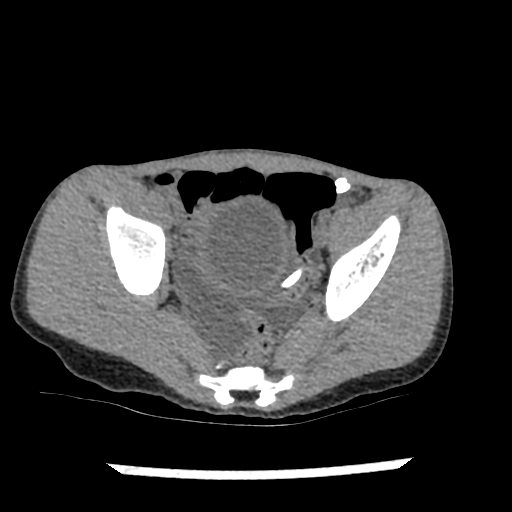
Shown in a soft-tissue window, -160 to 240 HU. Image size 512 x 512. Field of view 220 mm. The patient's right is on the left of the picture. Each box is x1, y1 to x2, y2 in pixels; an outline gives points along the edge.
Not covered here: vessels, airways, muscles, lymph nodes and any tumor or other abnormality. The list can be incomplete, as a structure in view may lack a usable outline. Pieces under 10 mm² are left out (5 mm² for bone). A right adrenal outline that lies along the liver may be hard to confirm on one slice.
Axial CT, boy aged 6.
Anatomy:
| Structure | Location |
|---|---|
| Small intestine | outline [240, 165, 264, 173, 261, 193, 235, 199, 216, 209, 203, 229, 197, 257, 181, 251, 172, 208, 163, 196, 146, 184, 145, 178, 156, 172, 174, 169, 217, 171] |
| Large intestine | outline [294, 170, 331, 177, 334, 181, 336, 202, 313, 216, 314, 244, 310, 255, 313, 276, 306, 292, 291, 305, 271, 307, 267, 304, 271, 295, 295, 285, 302, 277, 303, 270, 292, 252, 286, 221, 276, 206, 262, 197, 262, 192, 269, 173]; x1=348 y1=187 x2=365 y2=200 |
| Urinary bladder | outline [244, 198, 262, 200, 279, 214, 285, 226, 288, 253, 284, 271, 271, 288, 252, 297, 239, 298, 223, 293, 207, 281, 201, 268, 200, 245, 212, 217, 228, 204] |
| Rectum | x1=236 y1=310 x2=273 y2=364 |
| Bones | outline [113, 206, 158, 226, 164, 235, 162, 276, 157, 287, 147, 295, 128, 291, 116, 271, 106, 230, 107, 213]; outline [250, 366, 254, 368, 258, 367, 262, 370, 263, 378, 272, 383, 277, 383, 286, 376, 291, 375, 293, 377, 291, 386, 287, 389, 276, 392, 274, 394, 275, 399, 265, 406, 260, 406, 256, 403, 260, 397, 261, 391, 254, 385, 246, 389, 232, 388, 228, 393, 233, 400, 227, 404, 222, 404, 215, 398, 215, 391, 212, 388, 203, 385, 199, 379, 201, 375, 213, 378, 224, 377, 230, 370]; outline [390, 216, 395, 216, 398, 221, 399, 234, 384, 274, 360, 306, 340, 320, 331, 319, 327, 312, 325, 296, 334, 264, 343, 255, 368, 239] |
| Skin surface | outline [216, 150, 281, 152, 327, 166, 405, 180, 426, 192, 437, 207, 447, 233, 453, 270, 453, 305, 445, 344, 437, 360, 418, 379, 395, 389, 295, 417, 252, 419, 210, 415, 150, 395, 120, 393, 95, 385, 73, 373, 20, 326, 12, 309, 12, 288, 20, 253, 36, 213, 65, 178, 100, 164, 150, 163] |